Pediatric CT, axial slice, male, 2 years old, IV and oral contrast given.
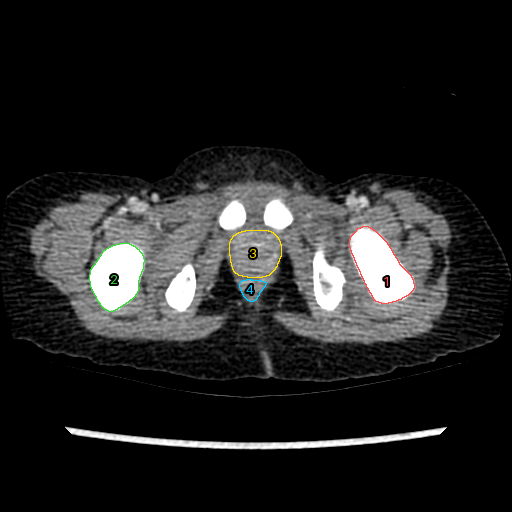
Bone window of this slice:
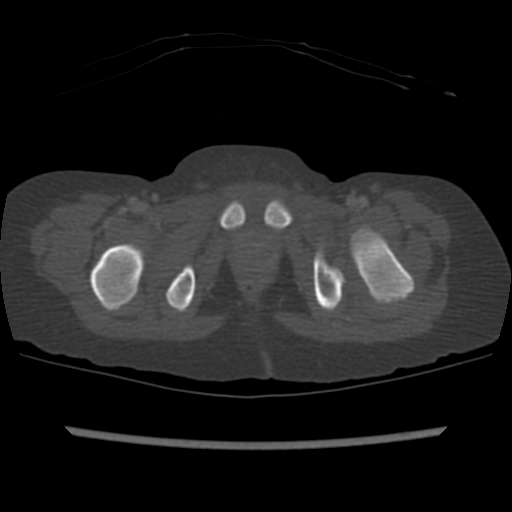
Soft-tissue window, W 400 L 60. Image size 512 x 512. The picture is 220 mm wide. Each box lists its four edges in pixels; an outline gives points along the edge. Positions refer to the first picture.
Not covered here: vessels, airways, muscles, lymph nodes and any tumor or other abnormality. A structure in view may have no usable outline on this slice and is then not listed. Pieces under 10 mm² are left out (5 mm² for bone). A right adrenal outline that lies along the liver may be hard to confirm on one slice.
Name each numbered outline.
1: left proximal femur
2: right proximal femur
3: prostate
4: rectum
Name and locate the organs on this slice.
Rectum: left=239, top=279, right=266, bottom=301
Prostate: outline (245, 230) (268, 230) (278, 237) (281, 244) (281, 256) (277, 266) (269, 275) (247, 277) (238, 275) (233, 271) (229, 255) (229, 242) (233, 235)
Right proximal femur: outline (126, 242) (139, 249) (144, 258) (143, 269) (138, 281) (139, 288) (135, 296) (128, 302) (113, 311) (108, 311) (100, 305) (90, 287) (90, 269) (103, 250) (112, 245)
Left proximal femur: outline (362, 226) (368, 226) (375, 230) (387, 242) (399, 263) (411, 275) (414, 288) (408, 295) (388, 303) (381, 303) (373, 299) (349, 247) (350, 236) (357, 228)
Other bones: outline (188, 264) (193, 268) (195, 276) (194, 295) (191, 302) (185, 310) (178, 311) (167, 302) (165, 293) (172, 280); outline (235, 200) (243, 206) (245, 211) (245, 220) (240, 226) (233, 229) (226, 229) (220, 225) (219, 218) (224, 209); outline (276, 199) (284, 205) (292, 217) (291, 222) (281, 229) (276, 229) (267, 225) (264, 221) (264, 212) (267, 204) (272, 200); outline (319, 250) (322, 251) (323, 258) (326, 263) (329, 266) (338, 268) (343, 274) (345, 280) (342, 285) (342, 298) (332, 310) (322, 308) (316, 301) (314, 295) (313, 260)
Skin surface: outline (225, 145) (284, 150) (330, 178) (344, 179) (369, 173) (417, 175) (445, 181) (461, 190) (483, 215) (510, 259) (510, 303) (496, 334) (480, 347) (423, 365) (362, 379) (310, 383) (271, 379) (205, 381) (99, 365) (51, 353) (27, 342) (15, 332) (1, 303) (4, 299) (0, 271) (1, 209) (15, 189) (32, 178) (60, 171) (156, 178) (200, 150)